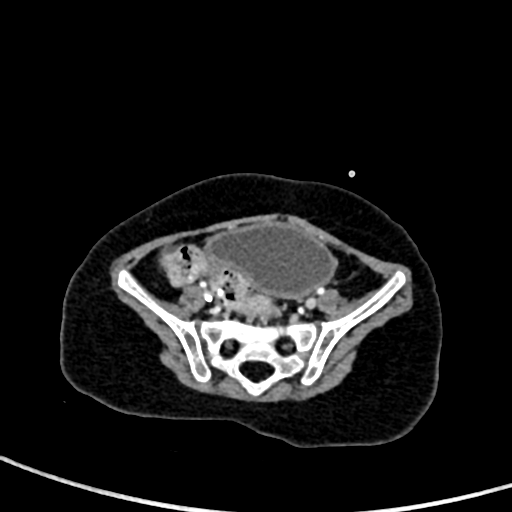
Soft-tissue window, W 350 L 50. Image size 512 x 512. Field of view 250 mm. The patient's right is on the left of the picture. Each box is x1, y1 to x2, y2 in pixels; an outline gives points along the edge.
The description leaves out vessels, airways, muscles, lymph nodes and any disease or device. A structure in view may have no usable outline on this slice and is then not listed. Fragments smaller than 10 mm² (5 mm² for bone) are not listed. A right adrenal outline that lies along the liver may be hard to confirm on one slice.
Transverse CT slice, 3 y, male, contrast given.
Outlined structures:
- Large bowel: outline [174, 243, 190, 244, 204, 254, 212, 267, 236, 272, 252, 290, 274, 299, 281, 316, 249, 317, 226, 309, 216, 303, 209, 283, 203, 278, 184, 287, 174, 287, 167, 279, 158, 256, 162, 247]
- Bladder: outline [276, 221, 289, 222, 326, 246, 335, 261, 335, 269, 325, 284, 300, 297, 277, 297, 257, 290, 238, 271, 219, 267, 208, 260, 205, 244, 211, 236]
- Bone: outline [122, 270, 129, 275, 148, 298, 163, 310, 182, 321, 194, 323, 194, 329, 199, 340, 203, 361, 209, 371, 209, 377, 206, 381, 199, 381, 193, 374, 186, 351, 172, 328, 153, 310, 118, 284, 119, 274]; outline [225, 320, 262, 329, 287, 328, 300, 324, 313, 325, 315, 338, 305, 351, 301, 360, 303, 365, 297, 371, 273, 381, 254, 395, 238, 378, 212, 363, 214, 356, 202, 335, 202, 323] with a hole [281, 335, 288, 335, 295, 342, 297, 350, 294, 354, 283, 357, 275, 350, 273, 343] with a hole [232, 338, 236, 339, 241, 347, 232, 358, 224, 359, 219, 354, 219, 347, 224, 340] with a hole [244, 361, 267, 362, 274, 368, 274, 372, 264, 380, 252, 382, 239, 371, 239, 366]; outline [398, 271, 404, 275, 404, 282, 385, 303, 347, 330, 330, 350, 319, 375, 311, 383, 303, 383, 302, 379, 309, 366, 310, 357, 321, 333, 322, 323, 338, 320, 362, 306, 382, 289]
- Body surface (skin): outline [238, 172, 264, 173, 346, 187, 382, 209, 414, 241, 435, 282, 442, 335, 435, 396, 422, 419, 404, 436, 369, 447, 299, 448, 229, 422, 156, 419, 123, 413, 83, 394, 65, 377, 59, 355, 64, 296, 70, 279, 92, 246, 114, 226, 165, 196, 200, 180]